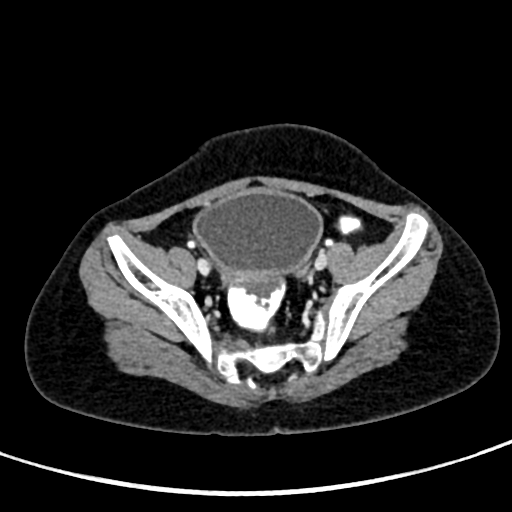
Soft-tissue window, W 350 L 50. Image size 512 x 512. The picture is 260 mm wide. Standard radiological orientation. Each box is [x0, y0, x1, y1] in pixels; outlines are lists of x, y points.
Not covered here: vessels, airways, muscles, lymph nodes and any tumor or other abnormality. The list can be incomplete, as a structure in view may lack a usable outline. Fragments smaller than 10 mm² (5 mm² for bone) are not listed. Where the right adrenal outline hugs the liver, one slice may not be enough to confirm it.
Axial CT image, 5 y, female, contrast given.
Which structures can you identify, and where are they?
Large intestine: outline 271,276 282,276 286,284 268,328 262,332 253,332 241,328 234,321 229,310 228,287 230,282 241,277; outline 341,214 351,214 359,217 363,223 362,227 358,231 349,235 340,234 336,228 336,221; 7.9 cm²
Urinary bladder: outline 251,189 296,195 320,214 322,227 319,239 307,259 296,269 273,275 230,274 217,265 196,237 192,225 200,211 227,196; 22.7 cm²
Bones: outline 114,235 119,236 130,251 152,273 166,283 184,290 193,298 205,321 209,335 211,350 209,361 158,305 126,279 108,241 108,238; outline 413,213 427,222 420,246 409,261 364,302 347,337 332,358 322,362 314,372 308,371 294,357 267,372 249,359 238,356 233,360 238,380 236,383 229,381 229,377 219,370 218,359 224,353 244,354 267,347 310,342 320,314 323,333 316,342 324,350 329,312 338,291 345,285 363,280 385,260 402,236 408,215
Skin surface: outline 270,123 305,124 344,138 430,205 464,239 489,279 499,314 499,346 484,376 452,397 391,419 334,431 260,439 181,435 127,427 73,413 47,400 28,374 24,355 25,329 38,293 79,229 99,210 156,178 209,140 233,130